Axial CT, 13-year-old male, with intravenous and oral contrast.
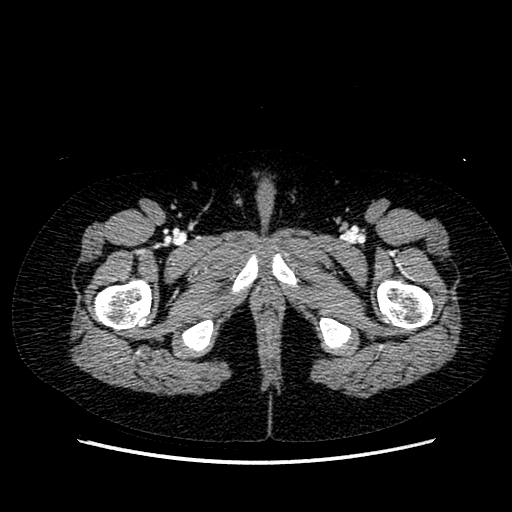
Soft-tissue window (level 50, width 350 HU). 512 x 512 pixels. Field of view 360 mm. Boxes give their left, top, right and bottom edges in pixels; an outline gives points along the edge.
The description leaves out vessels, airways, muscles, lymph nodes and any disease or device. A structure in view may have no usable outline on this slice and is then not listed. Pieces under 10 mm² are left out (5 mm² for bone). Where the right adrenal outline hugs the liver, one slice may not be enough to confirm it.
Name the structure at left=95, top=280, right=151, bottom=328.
Right proximal femur.
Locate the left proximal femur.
At left=377, top=281, right=432, bottom=327.
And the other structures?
- Rectum: left=261, top=314, right=276, bottom=332
- Other bones: left=183, top=320, right=213, bottom=350; outline (252, 257) (254, 257) (257, 261) (256, 276) (247, 285) (239, 289) (236, 289) (234, 287) (234, 281); outline (276, 255) (278, 255) (281, 258) (293, 273) (295, 277) (295, 281) (293, 283) (284, 282) (277, 278) (274, 274) (272, 265); left=320, top=318, right=349, bottom=347
- Skin surface: outline (248, 150) (299, 152) (318, 160) (337, 174) (387, 170) (424, 176) (453, 189) (479, 211) (510, 255) (511, 272) (510, 295) (497, 338) (482, 373) (473, 384) (453, 399) (418, 417) (358, 437) (315, 443) (201, 443) (149, 435) (102, 419) (34, 374) (22, 358) (14, 338) (12, 298) (24, 257) (55, 211) (78, 191) (106, 178) (150, 170) (193, 175) (220, 156)